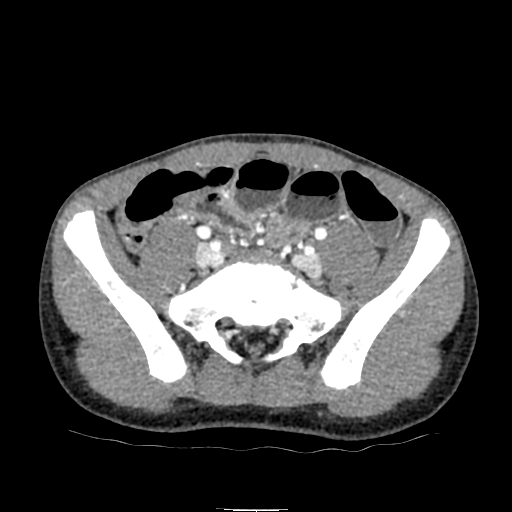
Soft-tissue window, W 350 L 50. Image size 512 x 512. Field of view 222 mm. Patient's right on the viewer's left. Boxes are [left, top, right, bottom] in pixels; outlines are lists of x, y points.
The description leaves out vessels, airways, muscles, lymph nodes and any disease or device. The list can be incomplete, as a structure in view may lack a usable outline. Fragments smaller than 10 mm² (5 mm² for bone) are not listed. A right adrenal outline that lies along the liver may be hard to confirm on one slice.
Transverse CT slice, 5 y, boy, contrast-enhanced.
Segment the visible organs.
The large bowel is at outline 226,164 236,168 227,187 201,191 188,199 154,227 139,253 131,253 125,248 116,232 116,213 145,174 160,167 191,170; outline 347,168 356,169 372,179 399,209 401,229 391,246 374,245 369,240 363,226 348,211 340,182 340,173; area 14.9 cm². Small bowel: outline 254,158 275,160 294,174 306,170 333,172 344,205 342,212 318,223 305,237 273,248 265,242 265,223 282,213 284,207 277,205 255,219 255,235 241,237 230,234 227,239 237,248 237,254 225,254 223,244 212,227 193,213 181,209 200,194 227,189 238,173 238,166; area 16.7 cm². Bone: outline 87,210 93,212 98,237 111,267 130,289 150,305 179,350 186,368 178,379 165,382 150,373 145,352 137,336 66,243 63,237 66,226 76,214; outline 237,262 279,266 293,277 287,280 292,289 298,290 302,284 338,302 341,308 339,320 313,341 302,342 294,352 269,360 267,357 283,347 284,340 293,329 288,319 280,318 273,324 262,326 242,325 230,316 223,316 215,321 214,327 226,348 241,358 236,363 228,360 207,341 199,341 176,323 168,310 173,298 234,268; outline 427,218 435,219 449,238 444,254 374,338 364,358 359,381 339,389 327,385 321,374 326,359 358,311 386,290 401,273 416,246 422,222. Body surface (skin) at outline 230,133 293,134 328,142 415,182 435,195 449,210 460,230 473,269 478,295 478,326 473,352 459,385 431,417 400,433 356,442 247,428 152,433 102,419 77,404 63,389 46,356 38,317 42,255 59,208 76,188 97,175 185,142.